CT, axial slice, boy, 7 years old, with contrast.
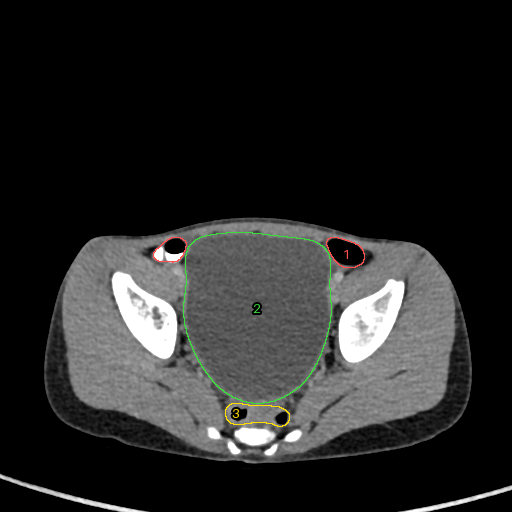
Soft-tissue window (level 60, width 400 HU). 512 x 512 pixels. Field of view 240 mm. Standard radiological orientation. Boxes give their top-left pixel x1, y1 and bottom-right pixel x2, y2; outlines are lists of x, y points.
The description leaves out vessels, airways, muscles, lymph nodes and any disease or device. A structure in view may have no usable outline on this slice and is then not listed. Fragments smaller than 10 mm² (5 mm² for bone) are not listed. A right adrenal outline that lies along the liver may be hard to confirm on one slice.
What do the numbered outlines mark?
1: large intestine
2: urinary bladder
3: rectum
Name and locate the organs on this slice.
[{"structure": "large intestine", "location": ["x1=153 y1=237 x2=186 y2=262", "x1=326 y1=237 x2=364 y2=267"], "area": "about 3.4 cm² on this slice"},
{"structure": "urinary bladder", "location": ["outline [226, 232, 309, 239, 322, 245, 329, 254, 331, 315, 321, 354, 306, 380, 274, 401, 246, 402, 220, 389, 201, 366, 186, 333, 183, 302, 187, 248, 201, 236]"], "area": "about 47.0 cm² on this slice"},
{"structure": "rectum", "location": ["x1=225 y1=403 x2=289 y2=426"], "area": "about 2.7 cm² on this slice"},
{"structure": "skeleton", "location": ["outline [116, 272, 128, 274, 141, 289, 162, 299, 173, 309, 176, 316, 176, 338, 173, 351, 167, 358, 160, 358, 147, 349, 134, 336, 124, 321, 112, 287, 112, 278]", "x1=208 y1=427 x2=219 y2=438", "x1=228 y1=442 x2=239 y2=453", "x1=235 y1=427 x2=273 y2=445", "x1=266 y1=444 x2=277 y2=454", "x1=285 y1=430 x2=301 y2=441", "outline [389, 279, 401, 281, 404, 286, 393, 325, 386, 338, 372, 353, 358, 362, 349, 362, 342, 355, 339, 346, 338, 332, 341, 315, 349, 305, 379, 291]"]},
{"structure": "outer skin contour", "location": ["outline [232, 217, 304, 221, 359, 237, 402, 240, 428, 251, 451, 280, 469, 339, 471, 387, 458, 419, 431, 439, 408, 447, 288, 463, 214, 461, 151, 451, 97, 437, 64, 422, 53, 410, 46, 394, 44, 354, 56, 296, 78, 252, 101, 236, 164, 233, 196, 221]"]}]